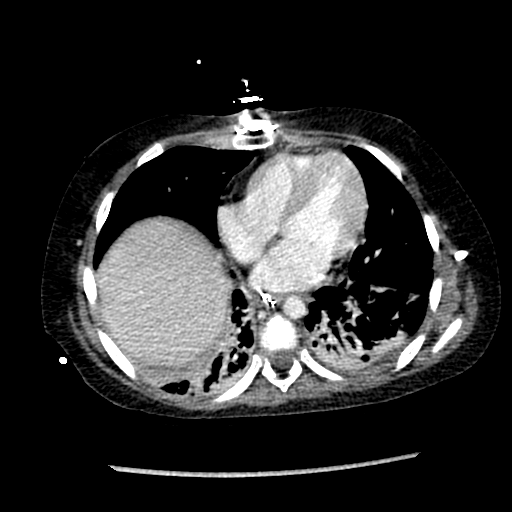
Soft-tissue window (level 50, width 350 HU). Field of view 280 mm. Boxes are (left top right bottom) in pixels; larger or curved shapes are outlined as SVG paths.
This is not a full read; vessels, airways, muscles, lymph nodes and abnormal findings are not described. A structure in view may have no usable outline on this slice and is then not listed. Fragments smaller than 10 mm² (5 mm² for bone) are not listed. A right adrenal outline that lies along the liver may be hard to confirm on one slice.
Transverse CT slice, female, 8 years old, with intravenous and oral contrast.
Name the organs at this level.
Spinal canal, right lung, left lung, heart, esophagus, left breast and liver.
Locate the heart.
Outline M294 145L343 150L363 182L367 216L353 254L332 282L303 292L279 293L250 284L226 253L218 232L217 206L226 185L247 164L264 152Z.
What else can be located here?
- Spinal canal: (270 349 293 369)
- Right lung: outline M179 146L251 152L253 155L230 177L219 194L215 208L216 239L178 215L150 213L128 223L96 261L98 237L121 187L142 165Z
- Left lung: outline M349 146L368 152L401 184L419 212L431 247V284L425 312L417 328L410 332L402 322L392 335L371 339L368 346L355 331L357 319L364 313L363 306L375 303L377 294L396 292L398 288L370 283L363 298L350 291L359 283L350 275L349 267L355 250L366 243L370 205L362 174L345 151Z with a hole M377 247L382 248L381 253L365 264L362 259L366 255L371 256Z with a hole M402 290L418 291L422 296L407 305Z
- Esophagus: (259 291 281 309)
- Left breast: outline M361 110L380 112L405 123L434 150L436 155L432 165L423 171H415L388 148L361 134L354 125L355 116Z
- Liver: outline M148 220H168L191 230L212 249L225 275L226 303L217 339L199 357L179 365H154L129 355L110 332L101 308L100 277L109 252L129 228Z
- Bones: (83 268 96 302); (96 193 113 230); outline M100 332L104 333L127 358L132 366V376L128 375L111 358L101 342L99 336Z; (138 143 162 164); outline M255 354L260 358L261 365L257 369L250 383L236 396L220 401L218 398L240 380L249 369L252 364L253 356Z; (231 132 276 149); (262 318 295 349); outline M294 361H297L299 363L301 371L285 391H283L278 386L272 383L262 373L264 364L268 362L275 374L274 378L276 380H284L290 375L289 371Z; outline M304 349L315 362L332 373L336 374L339 378L330 379L328 377L316 373L301 359V352Z; outline M365 146H372L377 148L386 155L400 169V178Z; outline M419 336H422L424 339L416 354L405 365L402 367H398V362L401 353L409 344Z; (424 216 439 251); (430 279 441 310); outline M457 319H459L461 323L456 332L440 348L436 351H433L434 346L439 341L445 331Z
- Skin surface: outline M251 106L277 110L337 106L380 112L408 124L438 153L485 223L499 271V320L489 345L472 366L447 381L384 403L338 411L244 419H176L132 411L106 400L83 380L48 333L41 308L42 270L48 237L58 205L72 177L99 144L139 122L171 114H227Z